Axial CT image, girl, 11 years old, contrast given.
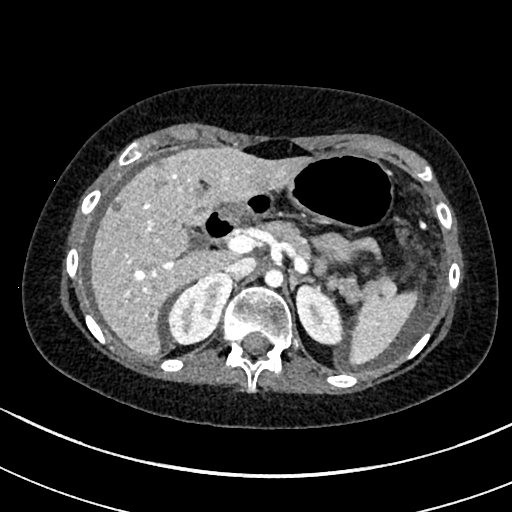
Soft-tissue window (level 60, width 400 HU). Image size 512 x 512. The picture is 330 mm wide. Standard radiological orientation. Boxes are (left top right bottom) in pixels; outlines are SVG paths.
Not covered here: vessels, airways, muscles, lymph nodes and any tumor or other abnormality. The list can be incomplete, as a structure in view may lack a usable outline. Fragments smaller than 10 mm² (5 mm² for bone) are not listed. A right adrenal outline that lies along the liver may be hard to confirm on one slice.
Anatomy:
Spinal canal: (243 334 268 355)
Liver: outline M200 148H232L267 160L296 157H307L308 160L294 170L281 188L212 206L201 224L186 229L188 247L181 258L203 251H228L242 256L186 283L160 305L156 317L159 352L153 356L144 355L118 337L98 307L91 282L94 240L109 205L140 171L173 154Z
Gallbladder: (190 237 205 249)
Spleen: outline M411 290L418 292L416 302L391 342L368 361L359 364L351 363L349 352L354 327L366 298L378 296L387 302Z
Stomach: (225 192 275 223); outline M337 152L362 154L378 161L387 170L393 187V203L388 216L379 226L351 230L301 211L287 200L288 184L300 166L314 158Z
Pancreas: outline M273 220H286L293 223L296 226L300 236L308 243L311 253L316 257L322 255L324 256L327 261V270L324 275L320 277L317 276L312 270V263L301 255L289 242L276 240L272 234L258 226L261 223Z; outline M336 271L344 278L350 272L355 273L356 282L362 289L368 280L377 281L381 276H387L396 286L397 291L394 296L387 300L377 294H371L360 301L348 304L339 294L337 289L329 290L325 286L324 283L326 278Z
Duodenum: (201 209 236 242)
Small intestine: (310 232 382 263)
Large intestine: outline M394 216H398L404 219L410 223L416 230L424 249L423 255L419 259H411L408 257L400 244L394 230Z
Left adrenal gland: (290 274 314 292)
Right kidney: outline M218 272L230 276L232 287L221 310L217 325L208 336L200 341L191 344L179 343L172 335L169 327V314L175 301L183 291L194 285L200 278Z
Left kidney: (296 286 341 345)
Bones: (66 249 78 276); (82 190 100 213); outline M86 316H90L98 325L104 337L103 343L90 331L86 323Z; outline M133 143H136L143 148L141 156L129 163L121 165L119 162L121 155Z; (161 359 182 371); outline M249 288H264L278 295L287 307L291 323L290 343L279 354L281 369L277 373L264 368L258 374L253 389L248 386V376L241 366L226 364L232 350V341L225 337L224 331V316L228 305L243 290Z with a hole M258 329L267 336L274 347L267 353L268 360H260L252 364L241 357L242 349L238 342L249 331Z; (327 375 356 387); (408 334 429 358); (418 167 431 180); (436 203 451 228); (449 264 459 288)
Skin surface: outline M227 83L315 86L380 98L420 117L455 149L473 180L485 214L495 256L498 290L497 320L491 345L481 363L462 382L423 403L368 421L310 429H242L177 421L124 405L72 380L39 352L24 319V263L38 218L68 164L97 130L133 104L177 88Z